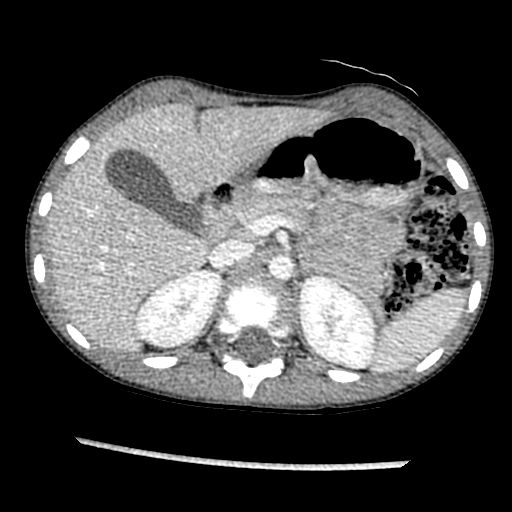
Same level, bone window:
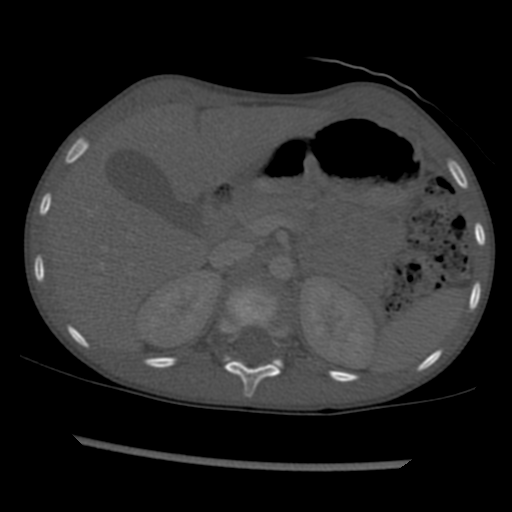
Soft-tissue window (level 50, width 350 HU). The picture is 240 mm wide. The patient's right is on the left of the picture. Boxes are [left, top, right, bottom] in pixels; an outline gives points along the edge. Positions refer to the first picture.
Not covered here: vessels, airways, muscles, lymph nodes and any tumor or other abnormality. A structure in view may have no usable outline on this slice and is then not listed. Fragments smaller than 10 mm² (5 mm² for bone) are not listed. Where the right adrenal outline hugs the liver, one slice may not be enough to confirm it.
Axial CT image, male, 5 years old.
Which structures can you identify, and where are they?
Liver at outline 168,104 198,109 304,107 333,110 338,115 310,131 280,139 240,176 191,198 177,196 163,168 141,151 120,148 107,157 105,177 121,195 158,215 173,230 209,242 200,266 162,282 137,307 135,324 143,347 135,351 120,351 100,345 86,336 69,317 59,299 49,243 52,208 62,184 104,133 135,114. Gallbladder: outline 121,150 132,150 145,155 163,174 178,200 189,204 199,204 203,211 200,225 194,229 179,227 115,189 108,180 105,164 112,153. Right kidney at outline 196,270 212,271 220,277 217,298 201,332 189,341 173,347 163,347 145,340 136,326 137,314 145,299 162,284. Duodenum: [201, 182, 235, 241]. Vertebral canal at [233, 328, 273, 365]. Pancreas: outline 255,196 284,196 304,200 317,224 356,248 382,258 384,284 378,296 375,299 366,298 307,267 301,256 305,228 293,215 278,211 243,218 239,210 240,201. The stomach is at outline 347,116 383,122 404,132 417,144 423,156 424,178 418,191 407,201 394,205 371,205 353,202 317,188 276,194 265,192 254,184 255,165 277,142 287,137 310,136 324,124. The left kidney is at outline 310,276 329,279 369,307 375,325 375,345 373,356 365,366 353,368 324,359 306,339 300,322 299,304 302,287. Small bowel: outline 320,191 362,208 397,216 404,229 404,241 401,248 392,256 381,256 353,245 324,227 317,220 307,198 309,193. Spleen at outline 452,289 463,290 462,306 447,334 414,363 394,371 373,371 371,365 382,327 420,299. Large bowel at outline 425,154 445,171 467,210 472,231 471,278 463,286 421,295 406,309 383,319 376,313 376,306 385,287 385,263 404,248 407,234 402,215 424,187 427,175. The bone is at [34, 254, 45, 282]; [39, 192, 52, 215]; [65, 137, 89, 163]; [67, 324, 89, 348]; [144, 356, 176, 368]; [219, 285, 277, 332]; outline 226,355 233,360 241,361 249,368 254,368 259,365 270,363 275,358 279,358 282,361 283,366 280,368 280,372 276,376 264,377 257,384 252,395 248,397 244,395 244,385 240,377 230,373 224,368 224,365 226,363 224,361 224,357; [328, 369, 359, 382]; [416, 348, 442, 371]; [447, 159, 468, 188]; [468, 281, 481, 311]; [473, 222, 485, 246]. The body surface (skin) is at outline 168,75 269,94 300,94 352,82 376,82 402,92 431,117 471,169 485,201 493,234 493,270 483,311 462,349 442,370 398,397 364,407 306,414 217,409 168,401 112,381 80,360 58,339 34,301 26,273 25,228 34,192 50,161 78,126 130,86 147,78.